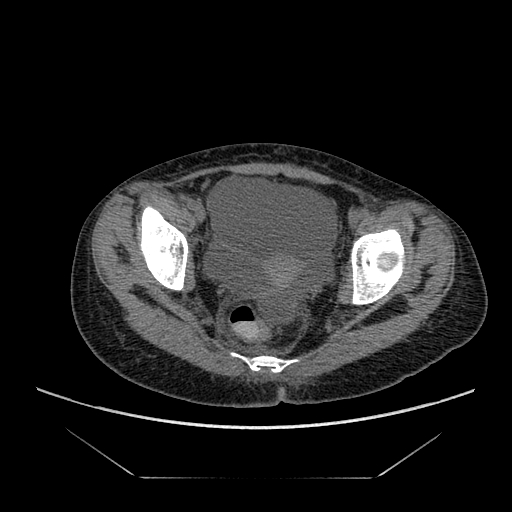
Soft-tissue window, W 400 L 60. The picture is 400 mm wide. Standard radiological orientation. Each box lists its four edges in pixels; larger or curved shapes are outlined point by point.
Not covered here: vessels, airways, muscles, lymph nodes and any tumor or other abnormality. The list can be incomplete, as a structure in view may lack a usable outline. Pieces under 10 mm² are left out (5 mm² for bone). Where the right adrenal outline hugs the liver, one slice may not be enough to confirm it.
Transverse CT slice, female, 15 years old.
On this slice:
- Rectum: outline (241, 302) (247, 302) (250, 304) (259, 318) (271, 332) (272, 336) (268, 341) (264, 343) (243, 342) (240, 341) (231, 332) (226, 322) (227, 314) (232, 306); 8.0 cm²
- Uterus and cervix: outline (279, 253) (293, 256) (297, 258) (300, 262) (300, 271) (297, 280) (294, 285) (287, 291) (279, 291) (273, 288) (268, 282) (264, 270) (265, 260) (269, 256); 6.9 cm²
- Bones: outline (148, 207) (156, 210) (186, 240) (187, 258) (183, 286) (180, 289) (172, 289) (159, 282) (146, 263) (141, 248) (141, 234) (142, 215); outline (259, 356) (271, 356) (277, 358) (280, 360) (278, 364) (281, 367) (281, 369) (279, 371) (273, 371) (270, 365) (261, 365) (256, 370) (252, 369) (250, 365) (254, 361) (254, 359); left=286, top=361, right=292, bottom=364; outline (386, 230) (394, 230) (400, 237) (403, 247) (401, 274) (381, 297) (368, 303) (354, 303) (352, 301) (354, 286) (351, 263) (353, 246) (367, 234)
- Skin surface: outline (253, 142) (288, 144) (331, 154) (416, 192) (446, 214) (466, 235) (485, 285) (487, 307) (477, 332) (437, 362) (391, 387) (352, 399) (306, 405) (200, 405) (141, 387) (105, 365) (80, 334) (70, 296) (74, 254) (87, 217) (114, 188) (148, 168) (209, 148)